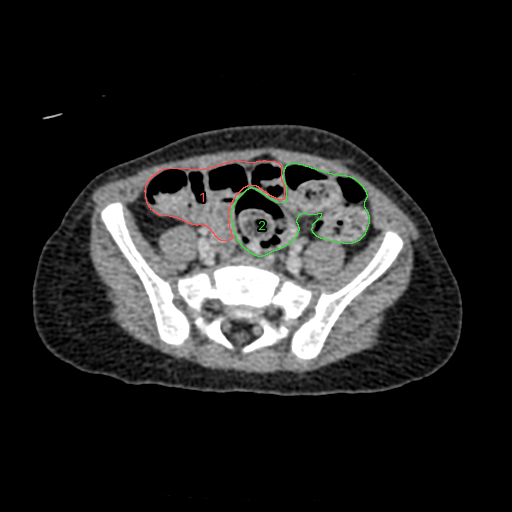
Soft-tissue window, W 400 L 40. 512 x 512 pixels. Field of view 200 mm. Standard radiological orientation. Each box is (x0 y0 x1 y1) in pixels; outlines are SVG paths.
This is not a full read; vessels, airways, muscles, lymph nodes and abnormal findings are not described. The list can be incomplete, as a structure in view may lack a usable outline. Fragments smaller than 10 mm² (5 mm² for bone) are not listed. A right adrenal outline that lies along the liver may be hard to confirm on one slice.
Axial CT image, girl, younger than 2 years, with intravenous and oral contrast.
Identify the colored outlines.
1: small intestine
2: large intestine
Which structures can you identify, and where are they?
Small intestine: outline M263 160L281 165L284 198L277 199L255 185L244 187L235 196L228 211L231 239H218L205 225L159 215L146 202L144 190L147 181L164 168L203 169L230 161Z
Large intestine: outline M289 163L350 176L363 186L367 194L364 206L369 223L359 240L343 243L320 238L311 228L321 214L302 213L296 220L299 227L297 235L285 246L257 256L240 244L231 222L234 202L250 187L278 202L285 201L283 171Z
Bones: outline M115 203H119L122 207L125 227L135 249L151 270L169 285L173 295L171 302L183 314L188 323L187 337L179 344L168 343L161 338L144 284L102 219L103 210L110 204Z; outline M227 266H251L271 272L279 279L274 288V296L285 282H291L310 292L309 301L296 317L286 319L285 309L272 302L257 307L246 304H227L218 297L207 296L201 300L197 309L192 307L179 292L180 280L199 274H205L211 287L214 288L216 286L214 272Z; (196 318 231 347); (244 321 287 351); outline M389 231L395 233L402 241L394 259L343 308L331 326L318 353L307 359L297 356L292 350V340L295 333L316 314L315 307L321 295L339 291L360 274L373 259Z
Skin surface: outline M251 124H298L338 134L374 158L420 207L454 275L462 309L456 346L437 370L405 385L367 393L285 396L207 392L127 383L83 371L65 363L44 345L35 326L32 308L36 267L47 240L83 188L105 170L186 136Z